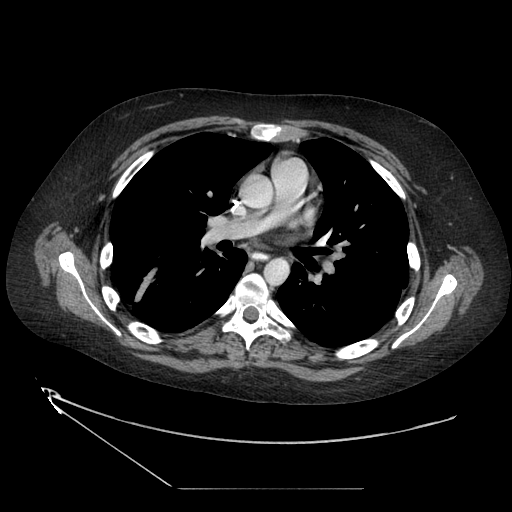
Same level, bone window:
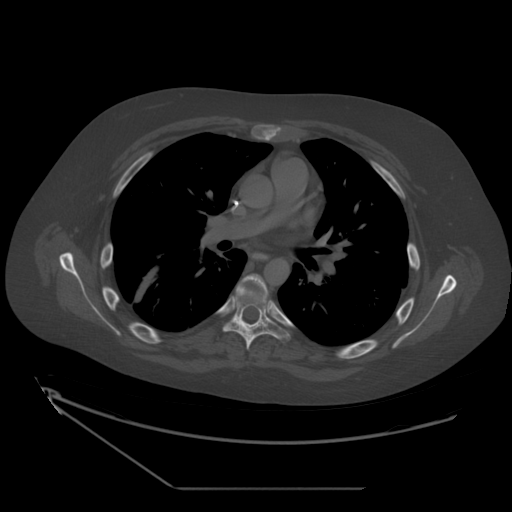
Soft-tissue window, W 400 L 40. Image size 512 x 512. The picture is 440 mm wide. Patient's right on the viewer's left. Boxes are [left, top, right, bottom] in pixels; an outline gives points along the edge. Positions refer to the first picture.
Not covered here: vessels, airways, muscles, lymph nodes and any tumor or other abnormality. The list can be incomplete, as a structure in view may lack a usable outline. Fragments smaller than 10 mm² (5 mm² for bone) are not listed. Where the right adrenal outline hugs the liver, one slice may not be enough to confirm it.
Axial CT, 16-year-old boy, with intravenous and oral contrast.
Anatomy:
Vertebral canal at outline 248,306 253,306 257,310 258,316 255,319 249,320 244,317 244,310. The right lung is at outline 201,132 265,142 272,149 233,184 225,209 216,215 205,214 207,220 199,239 199,252 206,248 227,260 218,245 228,240 233,248 247,255 239,278 227,298 210,315 182,331 163,331 143,320 118,288 114,276 114,245 110,238 112,211 128,183 161,150 with a hole 209,189 214,193 211,199 205,194 with a hole 155,265 158,267 155,281 141,300 133,303 142,277 with a hole 201,267 205,269 197,277 195,273; area 144.5 cm². The left lung is at outline 319,138 330,138 358,154 395,193 407,219 407,284 401,289 393,312 377,330 344,345 322,345 307,337 278,301 278,289 290,275 292,265 299,261 295,252 297,248 326,250 312,256 317,268 305,271 307,280 320,286 326,276 336,272 335,262 347,255 344,249 352,244 347,239 329,242 334,231 332,226 320,236 314,235 326,197 320,176 300,146 307,140 with a hole 357,203 360,205 354,213 353,207; area 122.7 cm². Esophagus: [250, 253, 268, 261]. Bone at outline 67,251 71,252 74,256 74,265 82,281 87,297 102,316 119,331 119,335 103,321 92,309 84,297 78,281 69,272 66,272 61,268 58,257 60,254; outline 108,243 110,243 112,246 111,261 107,266 103,268 100,264 100,255 103,248; outline 104,286 111,288 119,297 114,309 111,309 104,300 102,294 102,288; outline 147,152 151,152 151,156 142,166 132,174 130,179 119,193 114,196 113,191 124,172 140,156; outline 133,322 139,322 152,328 160,341 157,343 147,343 136,337 128,327; outline 249,274 257,274 261,277 268,289 267,298 291,322 292,326 284,325 268,313 266,314 289,333 288,339 283,338 280,340 272,335 262,334 258,335 247,349 245,340 241,335 234,331 224,331 222,329 236,310 234,308 224,315 217,312 235,294 236,286 242,278 with a hole 249,305 256,307 259,313 258,319 252,324 242,319 243,311; outline 259,124 273,125 275,127 279,126 281,129 269,140 259,139 255,137 252,133 254,127; outline 367,339 373,339 377,342 376,346 367,353 349,359 338,357 337,354 345,347; outline 371,161 379,164 395,178 402,189 405,197 400,196 389,185 373,167; outline 446,274 451,274 455,278 457,284 454,289 449,294 443,295 437,301 433,309 421,325 414,332 403,339 396,347 393,348 393,343 401,335 417,325 427,313 435,299 437,291 441,285 442,279; outline 411,297 414,299 411,311 407,319 402,324 399,324 396,316 396,311 407,299; outline 409,243 412,243 415,246 419,256 420,264 417,270 412,267 409,262 407,251 407,246. Body surface (skin): outline 172,88 214,88 252,94 341,94 396,106 436,125 452,140 469,164 499,222 510,255 509,295 497,326 458,361 416,385 374,399 331,405 260,403 154,383 122,373 32,332 12,309 6,292 6,262 22,212 71,142 97,116 130,98.